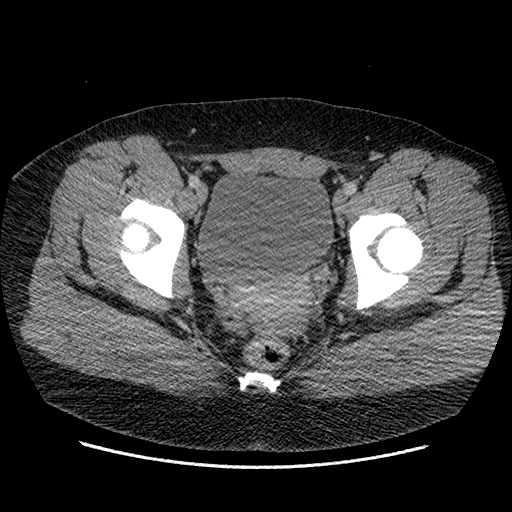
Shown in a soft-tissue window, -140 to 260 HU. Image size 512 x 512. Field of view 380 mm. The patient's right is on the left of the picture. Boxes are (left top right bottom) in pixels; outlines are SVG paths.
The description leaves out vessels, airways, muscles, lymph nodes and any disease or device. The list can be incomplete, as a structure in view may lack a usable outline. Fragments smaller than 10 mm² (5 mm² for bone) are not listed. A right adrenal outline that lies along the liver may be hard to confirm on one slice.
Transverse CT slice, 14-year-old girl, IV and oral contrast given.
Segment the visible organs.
[{"structure": "head of the right femur", "location": ["(120 224 149 252)"]},
{"structure": "bladder", "location": ["outline M223 175L313 181L322 185L329 199L332 226L330 245L324 257L307 267L278 273L238 272L205 264L195 252L196 242L216 182Z"]},
{"structure": "uterus with cervix", "location": ["outline M286 274L304 276L317 295L311 317L300 331L287 334L260 333L225 309L220 295L222 278L236 275Z"]},
{"structure": "rectum", "location": ["(243 336 289 369)"]},
{"structure": "head of the left femur", "location": ["(378 229 421 272)"]},
{"structure": "remaining bones", "location": ["outline M137 198L172 211L184 225L182 242L171 279V297L164 296L135 279L123 263L118 251L129 250L135 253L144 249L148 251L162 240L147 224L134 218H121L125 207Z", "outline M249 372H257L260 374L268 375L274 381L278 380L279 384L276 386L275 390L272 391L263 385L265 383L263 381L251 379L245 387L241 389L239 378H243Z", "outline M374 212L397 214L403 218L405 226L395 228L391 225L385 228L373 239L374 244L371 243L367 246L368 254L385 272L402 273L407 276L408 280L400 290L388 297L358 309L356 306L357 274L351 253L349 230L362 215L373 214Z"]},
{"structure": "body surface (skin)", "location": ["outline M273 97L305 98L404 118L484 155L493 164L510 219V293L487 364L461 407L447 419L381 443L325 453L268 455L192 451L158 445L107 431L52 406L24 363L1 293V218L17 172L52 146L114 116L162 104Z"]}]